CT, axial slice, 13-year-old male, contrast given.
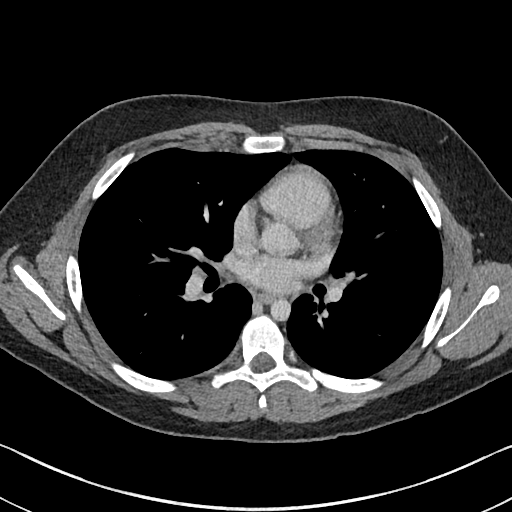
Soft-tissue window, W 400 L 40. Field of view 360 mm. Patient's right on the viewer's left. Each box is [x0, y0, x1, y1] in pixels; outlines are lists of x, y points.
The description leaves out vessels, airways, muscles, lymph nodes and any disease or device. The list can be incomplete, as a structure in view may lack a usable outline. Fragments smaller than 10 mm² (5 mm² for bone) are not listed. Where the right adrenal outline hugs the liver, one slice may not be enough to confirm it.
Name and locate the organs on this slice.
- Vertebral canal: [250, 352, 275, 372]
- Right lung: outline 170,148 245,156 272,154 273,174 239,208 233,220 231,248 219,260 210,258 196,245 186,249 167,248 195,261 183,292 177,295 183,301 202,300 208,304 217,290 237,284 251,297 251,312 230,351 218,363 192,375 161,379 131,367 102,336 84,298 78,252 88,216 112,183 131,164 with a hole 204,201 210,211 208,224 202,215 with a hole 152,253 167,256 172,261 149,264 153,259; [204, 267, 219, 291]
- Left lung: outline 307,150 358,152 384,162 415,191 439,237 441,282 427,320 415,338 392,361 364,377 341,377 311,365 300,356 288,338 288,321 295,300 305,294 312,298 315,310 311,314 324,330 324,321 330,315 329,304 338,302 351,284 369,273 357,274 354,269 340,269 342,274 337,275 331,269 344,233 344,210 338,190 330,178 296,156 with a hole 384,230 386,232 380,238 370,241; [314, 285, 325, 296]
- Heart: outline 290,169 309,171 327,185 337,207 337,227 326,271 308,280 297,291 283,295 246,283 231,272 223,260 234,249 234,226 240,210 276,174
- Thymus: outline 296,164 305,164 312,167 326,178 332,186 330,188 320,175 309,169 303,167 291,167 285,169 287,166
- Esophagus: [255, 291, 277, 304]
- Bone: outline 17,265 24,270 42,288 44,293 53,305 64,315 65,317 63,319 59,318 37,294 24,284 14,270 14,267; [66, 257, 81, 309]; outline 129,154 132,154 131,158 117,176 98,196 94,197 94,188 99,179 118,160; outline 114,365 121,366 147,378 166,382 170,384 173,387 173,389 170,391 152,392 137,388 119,375 114,369; outline 260,316 268,318 281,334 282,359 289,368 307,372 312,378 314,377 313,371 317,370 325,375 348,380 369,378 380,384 367,391 344,392 328,387 314,378 316,387 310,391 293,381 280,379 260,391 251,382 238,378 215,387 212,383 217,376 237,370 245,364 242,335 247,324 with a hole 260,351 266,351 277,365 268,372 254,374 247,364; [244, 137, 282, 152]; [259, 396, 265, 407]; outline 414,180 416,180 425,189 435,202 440,214 440,224 438,226 434,223 428,213 416,189; outline 447,289 450,291 450,297 445,315 434,336 426,345 423,346 426,326 438,300; outline 492,285 498,288 498,297 493,302 481,306 475,312 475,315 444,344 438,345 438,342 442,338 453,333 461,326 468,318 467,317 476,308 487,289
- Body surface (skin): outline 156,94 197,94 248,102 369,96 413,104 444,120 511,196 511,372 444,405 362,433 301,443 253,443 182,437 140,427 94,405 2,351 1,206 60,141 89,116 116,102